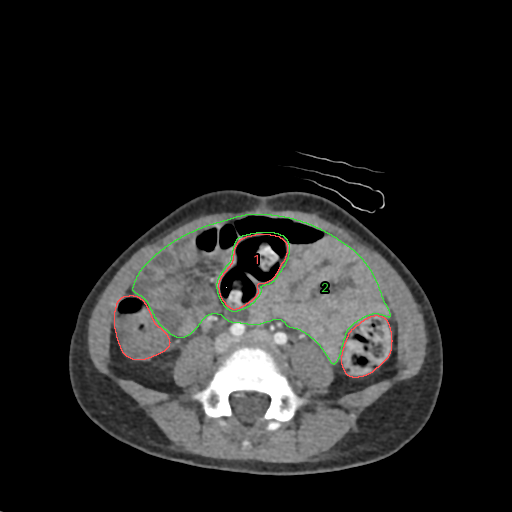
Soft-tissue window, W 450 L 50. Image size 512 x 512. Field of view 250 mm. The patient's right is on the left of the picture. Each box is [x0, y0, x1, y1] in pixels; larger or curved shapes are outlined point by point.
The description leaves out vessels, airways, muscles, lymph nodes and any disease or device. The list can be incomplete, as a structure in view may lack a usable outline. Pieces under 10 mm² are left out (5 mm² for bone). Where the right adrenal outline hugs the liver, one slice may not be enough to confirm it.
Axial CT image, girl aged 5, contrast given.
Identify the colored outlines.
1: large intestine
2: small intestine
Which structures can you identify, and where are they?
The small intestine is at outline 245,214 271,214 300,220 349,246 371,270 390,316 373,313 355,322 347,330 334,364 312,338 280,319 247,324 231,322 220,314 212,313 190,334 184,337 170,334 158,323 147,302 132,290 139,271 156,253 181,236 with a hole 257,232 282,235 289,245 288,257 274,280 260,287 261,291 252,303 232,311 218,295 217,280 231,260 236,240. Large intestine at outline 129,295 137,296 144,301 154,322 167,334 170,342 164,351 145,359 132,359 122,352 114,328 114,311 117,301 121,297; outline 255,234 279,236 287,244 287,253 275,276 271,280 257,285 256,296 245,305 232,309 222,300 218,283 232,262 237,242 246,236; [341, 315, 392, 377]. Bones: outline 244,348 259,349 267,354 276,371 286,380 292,393 303,400 288,420 267,419 265,414 272,399 269,394 255,389 237,389 230,392 228,403 231,414 228,416 209,416 204,404 194,397 195,394 205,391 210,386 216,373 235,352; [268, 422, 278, 429]. Skin surface: outline 222,190 259,195 307,191 325,196 357,217 417,280 431,304 439,327 442,376 437,399 427,421 400,449 364,465 321,473 263,475 216,470 171,461 136,449 104,431 82,409 71,384 69,351 76,320 87,295 112,262 158,221 198,196.